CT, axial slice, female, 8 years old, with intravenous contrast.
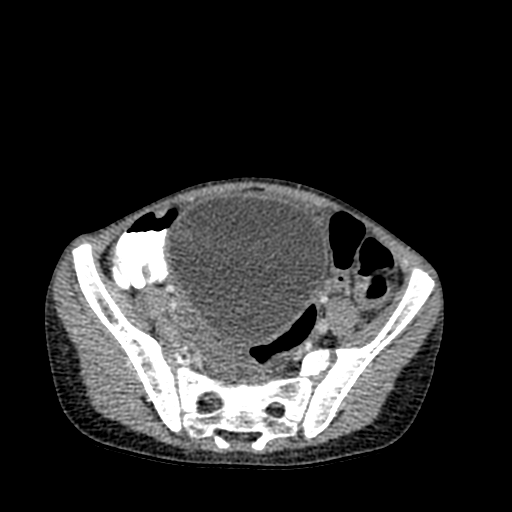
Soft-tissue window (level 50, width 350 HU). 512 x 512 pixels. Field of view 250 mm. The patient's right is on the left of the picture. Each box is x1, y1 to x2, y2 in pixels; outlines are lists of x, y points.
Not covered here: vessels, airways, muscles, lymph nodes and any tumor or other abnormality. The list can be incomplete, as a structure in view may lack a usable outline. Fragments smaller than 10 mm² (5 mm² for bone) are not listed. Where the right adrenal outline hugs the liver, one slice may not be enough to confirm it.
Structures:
Small intestine: outline [171, 204, 180, 204, 181, 207, 172, 218, 163, 240, 162, 256, 168, 278, 150, 283, 141, 289, 119, 286, 112, 278, 109, 267, 109, 255, 115, 241, 122, 231, 141, 214, 153, 208]; about 9.2 cm² on this slice
Urinary bladder: outline [224, 193, 263, 194, 287, 200, 314, 217, 323, 237, 327, 263, 315, 293, 283, 329, 263, 342, 235, 344, 220, 338, 186, 300, 165, 258, 168, 232, 180, 213, 197, 200]; about 44.6 cm² on this slice
Large intestine: outline [315, 299, 318, 299, 321, 306, 321, 316, 317, 329, 310, 339, 288, 357, 281, 372, 273, 374, 259, 369, 244, 357, 242, 353, 244, 350, 269, 343, 276, 339]; outline [332, 208, 349, 211, 360, 218, 368, 226, 369, 232, 394, 253, 398, 270, 397, 287, 393, 298, 383, 307, 363, 310, 349, 295, 325, 291, 331, 269, 326, 217]; about 18.2 cm² on this slice
Skeleton: outline [82, 244, 90, 245, 100, 281, 123, 316, 159, 345, 173, 376, 180, 405, 179, 368, 205, 376, 223, 389, 258, 387, 300, 377, 304, 358, 310, 352, 327, 350, 326, 367, 315, 375, 306, 376, 312, 383, 311, 391, 302, 417, 296, 423, 295, 435, 274, 437, 261, 449, 252, 447, 263, 434, 257, 430, 215, 427, 209, 435, 192, 437, 183, 423, 188, 412, 181, 406, 180, 428, 172, 430, 149, 398, 125, 350, 91, 308, 80, 287, 73, 250] with a hole [209, 389, 216, 390, 225, 405, 210, 416, 197, 414, 194, 410, 196, 396] with a hole [271, 401, 279, 401, 285, 406, 284, 418, 271, 419, 261, 411]; x1=215 y1=437 x2=228 y2=448; outline [415, 269, 425, 272, 433, 281, 424, 302, 400, 331, 371, 359, 340, 402, 328, 424, 314, 436, 307, 437, 303, 426, 305, 415, 315, 389, 337, 361, 336, 350, 361, 348, 376, 338, 402, 300]
Outer skin contour: outline [235, 177, 277, 178, 321, 190, 355, 215, 379, 226, 415, 250, 437, 274, 443, 294, 444, 317, 431, 381, 408, 429, 386, 447, 362, 457, 299, 469, 182, 466, 108, 449, 78, 430, 63, 411, 50, 371, 44, 309, 52, 273, 65, 248, 77, 237, 138, 214, 179, 190, 202, 182]